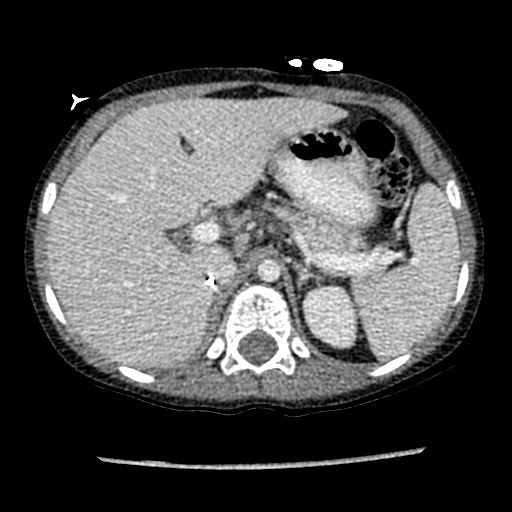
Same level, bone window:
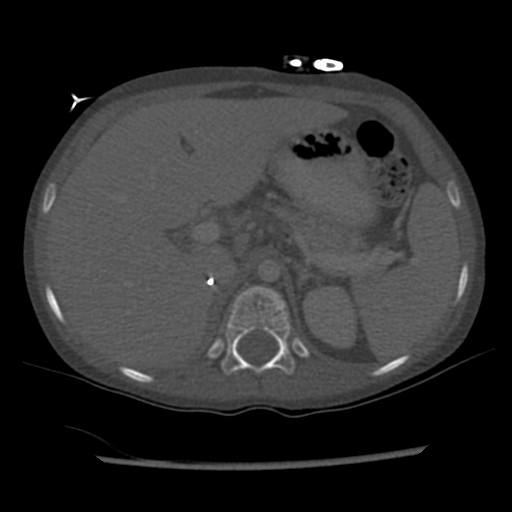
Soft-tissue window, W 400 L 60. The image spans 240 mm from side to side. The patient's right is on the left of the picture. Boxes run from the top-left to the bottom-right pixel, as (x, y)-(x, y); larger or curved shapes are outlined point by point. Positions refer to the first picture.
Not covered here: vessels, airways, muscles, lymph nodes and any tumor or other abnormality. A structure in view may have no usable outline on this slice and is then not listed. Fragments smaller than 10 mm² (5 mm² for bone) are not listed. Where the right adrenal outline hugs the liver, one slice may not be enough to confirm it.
Axial CT, girl aged 5, IV and oral contrast given.
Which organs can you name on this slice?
Spinal canal, liver, spleen, stomach, pancreas, large intestine and left kidney.
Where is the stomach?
Outline (326, 128) (340, 129) (349, 136) (369, 179) (375, 217) (358, 231) (344, 231) (319, 220) (290, 198) (273, 175) (274, 155) (287, 137) (301, 130).
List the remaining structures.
Spinal canal: (242, 332)-(274, 362)
Liver: outline (195, 97) (306, 97) (342, 108) (348, 114) (331, 125) (288, 125) (270, 146) (253, 185) (245, 194) (230, 205) (205, 207) (185, 224) (164, 234) (164, 239) (184, 254) (217, 246) (235, 260) (238, 269) (222, 294) (209, 306) (203, 333) (191, 354) (171, 367) (144, 370) (101, 355) (64, 311) (50, 270) (48, 223) (62, 188) (118, 117) (142, 106)
Spleen: outline (425, 183) (435, 185) (442, 192) (455, 218) (458, 232) (455, 286) (442, 317) (425, 337) (397, 355) (378, 358) (369, 347) (355, 295) (377, 284) (388, 271) (409, 258) (408, 219) (416, 194)
Pancreas: outline (265, 194) (269, 194) (311, 216) (327, 228) (354, 232) (364, 236) (371, 240) (373, 245) (369, 250) (358, 253) (322, 253) (310, 244) (303, 232) (296, 225) (276, 215) (265, 206)
Large intestine: outline (364, 118) (374, 118) (388, 124) (397, 132) (401, 140) (411, 167) (411, 188) (406, 200) (399, 205) (386, 206) (376, 197) (366, 162) (355, 138) (355, 127)
Left kidney: outline (330, 286) (342, 287) (353, 300) (356, 309) (357, 329) (355, 338) (351, 344) (343, 347) (331, 347) (315, 338) (308, 327) (304, 312) (303, 299) (306, 293) (316, 288)
Bones: (42, 183)-(55, 212); (46, 286)-(64, 322); (120, 366)-(153, 382); (208, 338)-(224, 358); outline (252, 286) (271, 289) (279, 293) (285, 302) (291, 327) (285, 339) (288, 343) (289, 355) (294, 361) (291, 373) (286, 373) (278, 367) (260, 372) (247, 367) (226, 374) (222, 368) (221, 362) (227, 354) (228, 346) (226, 324) (232, 313) (234, 301) (241, 292) with a hole (256, 323) (262, 325) (262, 328) (274, 337) (279, 347) (275, 355) (258, 369) (247, 362) (236, 349) (240, 338) (252, 330); (291, 337)-(308, 356); (371, 355)-(408, 375); (446, 181)-(460, 207); (456, 264)-(468, 301)
Skin surface: outline (321, 63) (332, 63) (374, 78) (405, 94) (444, 138) (469, 180) (483, 227) (484, 277) (477, 311) (459, 345) (432, 368) (381, 392) (340, 405) (306, 409) (184, 410) (114, 389) (70, 366) (48, 339) (32, 304) (24, 266) (24, 237) (28, 209) (38, 179) (78, 116) (110, 90) (160, 72) (218, 66) (279, 70)